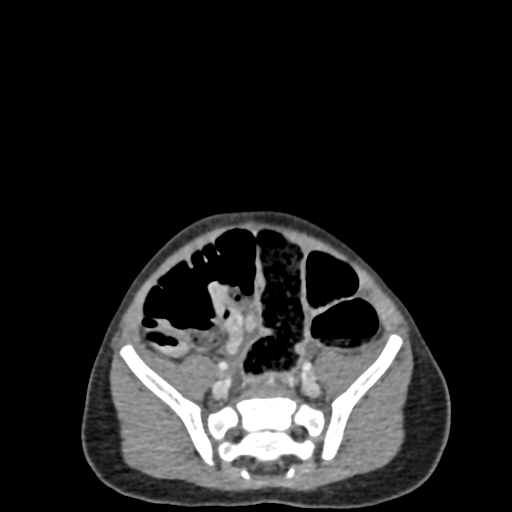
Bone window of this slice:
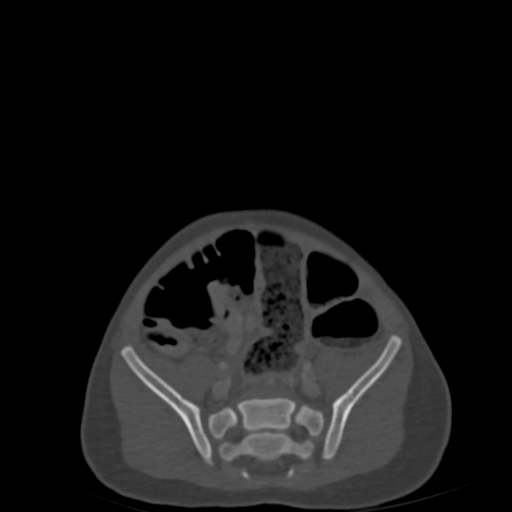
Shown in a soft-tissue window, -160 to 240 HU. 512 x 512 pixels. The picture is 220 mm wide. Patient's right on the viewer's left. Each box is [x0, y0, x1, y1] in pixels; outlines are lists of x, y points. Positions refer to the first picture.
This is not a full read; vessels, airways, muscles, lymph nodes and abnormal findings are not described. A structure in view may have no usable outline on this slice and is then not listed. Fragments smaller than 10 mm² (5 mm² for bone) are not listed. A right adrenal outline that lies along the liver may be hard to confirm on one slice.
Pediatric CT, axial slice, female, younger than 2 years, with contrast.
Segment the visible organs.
Small intestine: outline 235,225 254,231 261,285 258,328 244,346 238,361 235,363 197,351 182,336 163,327 141,329 138,321 140,303 151,283 177,260
Large intestine: [142, 329, 188, 359]; outline 259,228 275,230 349,263 359,276 363,293 381,317 383,330 378,338 352,351 328,350 310,339 295,372 280,377 245,380 240,368 242,355 259,332 261,321 262,282 256,239
Bones: outline 127,345 133,348 138,357 152,371 182,397 200,409 203,431 211,446 211,464 206,462 196,448 185,424 178,414 154,393 127,364 120,353 122,348; [208, 407, 237, 439]; outline 276,397 287,398 295,403 295,409 290,416 290,424 282,431 298,444 310,441 313,445 311,454 305,459 295,453 281,453 273,459 260,459 251,454 239,454 229,461 222,458 219,447 223,443 226,442 231,446 238,445 250,433 243,426 242,415 237,404 253,398; [295, 405, 323, 436]; outline 392,335 396,335 401,339 398,350 383,373 354,404 347,417 341,440 334,455 330,459 325,459 322,456 324,440 332,416 333,402 376,361
Skin surface: outline 234,212 283,212 320,226 369,266 411,315 443,375 451,408 449,433 439,462 416,489 371,507 349,509 305,508 266,502 187,507 130,497 109,487 92,470 82,445 82,414 90,373 116,309 142,269 175,234 203,218